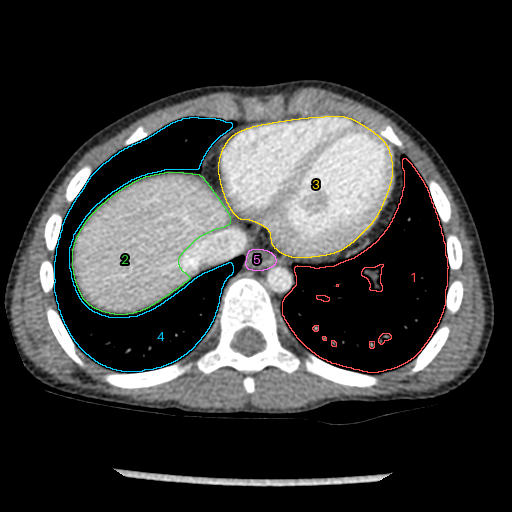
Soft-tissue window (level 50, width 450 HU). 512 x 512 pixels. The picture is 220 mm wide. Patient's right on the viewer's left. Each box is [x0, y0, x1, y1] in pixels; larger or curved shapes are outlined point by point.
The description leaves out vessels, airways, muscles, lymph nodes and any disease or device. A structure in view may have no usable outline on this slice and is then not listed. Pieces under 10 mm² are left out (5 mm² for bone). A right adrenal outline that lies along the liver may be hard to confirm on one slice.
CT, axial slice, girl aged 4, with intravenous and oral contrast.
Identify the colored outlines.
1: left lung
2: liver
3: heart
4: right lung
5: esophagus
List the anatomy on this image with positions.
Right lung: outline 189,117 220,119 231,122 232,127 211,145 198,169 165,169 142,175 98,203 73,235 69,248 71,277 79,297 90,309 109,317 128,317 154,308 204,272 228,262 232,263 233,272 223,284 213,321 191,350 177,360 153,369 112,369 95,361 78,346 58,309 54,292 54,261 62,224 90,176 103,163 170,123
Liver: outline 164,172 202,176 229,213 230,223 200,236 181,254 179,266 190,278 154,304 127,314 114,314 92,307 82,298 72,268 72,249 80,229 88,217 116,192 140,178
Heart: outline 324,116 351,118 377,134 391,155 391,182 377,216 349,245 326,255 291,257 274,248 265,227 240,219 232,212 220,184 219,157 227,140 246,128
Spinal canal: [235, 329, 262, 353]
Esophagus: [245, 249, 276, 270]
Left lung: outline 403,158 412,164 427,187 441,227 448,266 443,312 421,350 397,367 367,372 331,363 316,355 296,337 282,315 282,301 296,284 295,266 333,266 353,258 379,238 400,202 404,186 with a hole 380,264 383,265 380,274 382,289 371,290 368,279 361,272 365,267
Bones: [40, 261, 53, 291]; [45, 214, 61, 249]; outline 49,310 54,311 59,317 73,344 74,353 79,358 80,363 75,361 65,351 56,338 48,321 47,313; [66, 167, 89, 200]; [108, 367, 179, 388]; [126, 127, 146, 143]; outline 242,279 255,280 267,293 275,319 277,340 283,349 299,361 293,371 288,372 275,365 266,365 260,370 239,370 231,365 225,365 208,373 199,368 198,362 214,351 220,343 224,298 230,286 with a hole 246,325 258,329 267,342 262,352 251,357 232,351 228,345 234,332; [244, 378, 254, 392]; outline 314,358 321,360 336,368 369,376 373,378 374,382 368,386 350,386 327,379 307,369 306,363 313,363; [380, 127, 401, 145]; outline 444,327 448,329 448,335 439,351 422,369 414,371 413,369 422,351 435,334; [430, 182, 450, 221]; [447, 236, 462, 268]; [447, 282, 463, 311]
Skin surface: outline 296,80 340,84 384,104 427,140 453,176 479,236 493,301 489,342 475,371 454,389 426,399 348,401 296,413 193,413 143,408 73,395 38,379 20,354 4,309 2,292 28,221 45,190 69,158 111,123 172,94 207,86 264,85